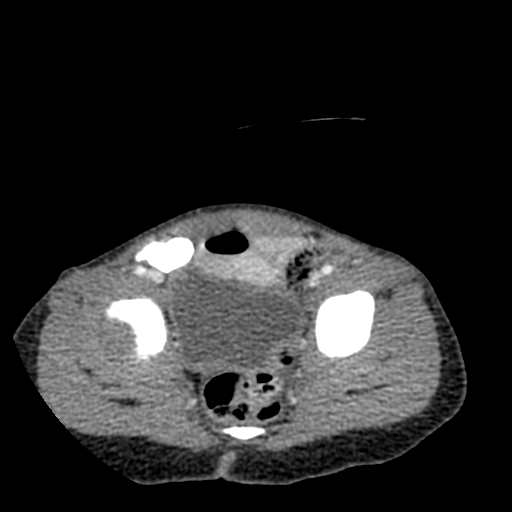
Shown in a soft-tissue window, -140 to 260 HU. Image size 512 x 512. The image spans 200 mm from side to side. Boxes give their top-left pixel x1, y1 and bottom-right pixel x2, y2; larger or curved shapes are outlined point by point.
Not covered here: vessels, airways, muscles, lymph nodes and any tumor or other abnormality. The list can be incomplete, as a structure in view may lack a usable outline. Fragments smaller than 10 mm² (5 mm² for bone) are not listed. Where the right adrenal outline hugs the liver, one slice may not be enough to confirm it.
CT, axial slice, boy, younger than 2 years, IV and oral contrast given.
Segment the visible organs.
- Large intestine: x1=134 y1=236 x2=193 y2=272; outline [297, 332, 302, 336, 304, 343, 294, 371, 285, 384, 284, 417, 280, 421, 270, 424, 236, 422, 231, 412, 240, 398, 246, 372, 250, 369, 266, 369, 270, 366]; outline [317, 244, 337, 248, 345, 252, 350, 259, 345, 265, 336, 266, 329, 263, 317, 269, 309, 282, 308, 291, 299, 294, 288, 292, 283, 288, 281, 282, 281, 272, 286, 261, 296, 250]
- Urinary bladder: outline [187, 266, 211, 281, 248, 283, 284, 292, 294, 300, 300, 311, 300, 321, 269, 363, 263, 366, 198, 366, 181, 358, 178, 327, 169, 304, 169, 282, 175, 272]
- Small intestine: outline [234, 224, 247, 226, 260, 237, 311, 236, 314, 241, 298, 246, 286, 256, 279, 270, 278, 283, 273, 287, 260, 286, 246, 280, 215, 279, 205, 275, 195, 266, 194, 253, 199, 239, 205, 234]
- Rectum: x1=199 y1=368 x2=244 y2=423
- Skeleton: outline [136, 298, 148, 298, 158, 307, 166, 330, 166, 340, 162, 350, 154, 355, 149, 355, 146, 359, 139, 358, 137, 355, 135, 349, 137, 346, 135, 341, 136, 335, 130, 324, 116, 317, 110, 317, 106, 311, 113, 302]; x1=224 y1=426 x2=263 y2=439; outline [357, 290, 367, 292, 374, 301, 369, 337, 356, 352, 341, 357, 330, 357, 320, 351, 317, 345, 315, 326, 318, 310, 328, 298]
- Outer skin contour: outline [235, 202, 263, 203, 299, 212, 403, 257, 426, 277, 457, 336, 466, 371, 463, 400, 442, 426, 412, 449, 388, 461, 289, 484, 253, 485, 226, 481, 138, 481, 98, 457, 63, 424, 38, 390, 18, 346, 18, 329, 30, 308, 68, 269, 172, 216, 201, 206]